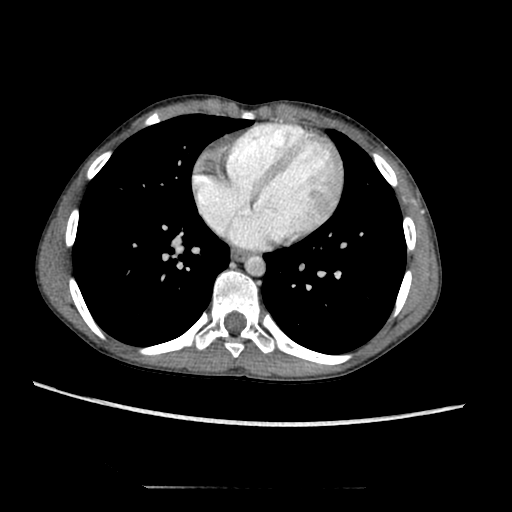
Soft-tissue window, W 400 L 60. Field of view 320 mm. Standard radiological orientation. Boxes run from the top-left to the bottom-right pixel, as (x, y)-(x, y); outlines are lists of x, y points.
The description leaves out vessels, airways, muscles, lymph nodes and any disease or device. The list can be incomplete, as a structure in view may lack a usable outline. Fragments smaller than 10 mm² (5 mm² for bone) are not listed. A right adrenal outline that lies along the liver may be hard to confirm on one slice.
Pediatric CT, axial slice, 10 y, boy.
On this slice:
Spinal canal: (223, 312)-(247, 333). Right lung at outline (190, 114) (249, 121) (244, 127) (226, 131) (212, 139) (195, 158) (189, 176) (197, 215) (227, 245) (229, 261) (215, 276) (205, 308) (181, 334) (152, 345) (125, 343) (99, 325) (74, 274) (72, 251) (78, 233) (80, 207) (88, 185) (120, 145) (145, 128) with a hole (182, 226) (186, 249) (180, 258) (190, 267) (188, 272) (177, 269) (174, 260) (161, 260) (163, 251) (172, 250) (169, 240) with a hole (192, 245) (202, 249) (201, 256) (189, 251). Left lung: outline (331, 131) (341, 133) (354, 142) (389, 185) (401, 213) (405, 241) (403, 276) (387, 318) (364, 343) (340, 353) (323, 353) (295, 341) (277, 323) (262, 296) (267, 267) (264, 256) (307, 238) (334, 214) (340, 203) (345, 181) (344, 161) (330, 136) with a hole (344, 240) (348, 246) (341, 250) (339, 243) with a hole (301, 261) (306, 267) (299, 272) (297, 266) with a hole (318, 269) (328, 273) (324, 278) (315, 274) with a hole (336, 269) (342, 271) (338, 280) (332, 273). Heart: outline (267, 121) (290, 122) (324, 135) (339, 154) (343, 181) (333, 211) (320, 225) (283, 247) (254, 251) (220, 237) (207, 225) (194, 201) (191, 178) (198, 156) (208, 145) (236, 130). The esophagus is at (232, 248)-(246, 263). The skeleton is at (65, 210)-(77, 245); outline (70, 280) (73, 280) (75, 282) (93, 322) (103, 337) (100, 337) (90, 328) (76, 307) (69, 289); outline (107, 152) (109, 153) (107, 160) (98, 171) (92, 177) (89, 178) (87, 173) (92, 163) (102, 154); outline (231, 271) (246, 276) (255, 285) (259, 309) (257, 325) (273, 340) (271, 351) (264, 352) (251, 338) (241, 336) (247, 320) (241, 312) (233, 309) (223, 318) (227, 336) (217, 336) (201, 349) (197, 347) (195, 337) (190, 345) (176, 350) (159, 354) (142, 353) (141, 351) (145, 348) (181, 336) (204, 313) (207, 320) (194, 336) (205, 329) (213, 321) (212, 309) (216, 281) (222, 274); (146, 114)-(159, 124); (225, 343)-(243, 357); (244, 114)-(253, 119); outline (267, 315) (289, 339) (298, 345) (320, 354) (349, 357) (341, 363) (337, 364) (320, 364) (283, 351) (278, 347) (276, 339) (273, 334) (263, 323) (264, 318); outline (374, 154) (381, 157) (393, 170) (397, 182) (395, 185) (392, 185) (381, 173) (376, 164); outline (408, 271) (411, 274) (410, 288) (401, 309) (395, 315) (394, 314) (396, 310) (396, 301) (398, 293) (404, 276); (403, 217)-(416, 249). Outer skin contour: outline (188, 94) (221, 96) (246, 104) (278, 100) (308, 102) (348, 116) (380, 140) (411, 175) (435, 231) (441, 286) (429, 316) (406, 338) (363, 367) (337, 379) (316, 383) (208, 379) (145, 371) (104, 356) (77, 335) (48, 306) (36, 281) (36, 252) (46, 222) (72, 176) (101, 143) (148, 106).